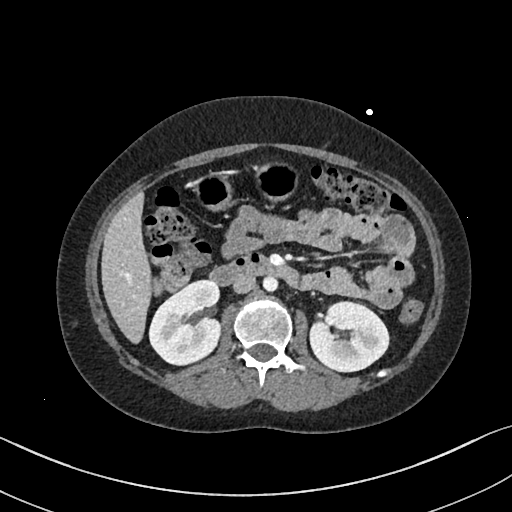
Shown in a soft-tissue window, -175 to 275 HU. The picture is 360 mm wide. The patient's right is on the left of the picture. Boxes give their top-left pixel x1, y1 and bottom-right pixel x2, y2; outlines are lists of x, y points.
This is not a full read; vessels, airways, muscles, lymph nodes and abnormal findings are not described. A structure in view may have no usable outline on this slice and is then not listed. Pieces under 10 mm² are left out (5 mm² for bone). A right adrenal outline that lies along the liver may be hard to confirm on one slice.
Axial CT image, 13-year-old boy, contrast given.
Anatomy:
Spinal canal at outline [260, 343, 268, 344, 274, 348, 275, 352, 271, 358, 266, 360, 259, 360, 248, 353, 248, 350, 253, 345]. The liver is at outline [139, 193, 143, 194, 140, 231, 150, 272, 150, 292, 143, 334, 134, 343, 122, 332, 108, 307, 101, 266, 104, 240, 111, 221]. The stomach is at outline [214, 173, 222, 174, 229, 181, 233, 194, 231, 203, 228, 207, 219, 212, 210, 211, 203, 207, 199, 203, 195, 192, 195, 185, 197, 181, 204, 175]; outline [269, 162, 283, 162, 294, 167, 299, 174, 299, 184, 296, 191, 285, 201, 276, 202, 267, 199, 260, 193, 255, 185, 254, 175, 256, 171, 262, 165]. Duodenum at outline [251, 252, 257, 252, 263, 255, 276, 266, 286, 265, 296, 269, 300, 273, 300, 280, 297, 288, 292, 287, 281, 277, 267, 274, 240, 277, 225, 286, 220, 286, 216, 281, 209, 278, 210, 273, 217, 267]. Small intestine at outline [242, 204, 294, 221, 298, 219, 301, 208, 316, 212, 335, 208, 353, 215, 402, 215, 415, 232, 415, 247, 409, 259, 415, 279, 401, 290, 403, 298, 391, 308, 380, 307, 359, 296, 327, 295, 317, 288, 299, 289, 303, 274, 337, 265, 348, 269, 355, 282, 367, 288, 366, 271, 387, 265, 394, 256, 386, 250, 380, 235, 365, 244, 344, 235, 338, 251, 304, 242, 276, 241, 225, 259, 222, 243]. The large intestine is at outline [163, 185, 170, 185, 177, 190, 180, 198, 179, 209, 194, 224, 196, 234, 211, 243, 213, 253, 210, 263, 195, 269, 189, 280, 175, 292, 165, 290, 154, 297, 152, 279, 160, 268, 150, 261, 149, 243, 142, 231, 142, 222, 147, 215, 154, 212, 153, 192]; outline [318, 163, 347, 170, 356, 176, 379, 184, 403, 198, 407, 203, 407, 209, 405, 212, 392, 210, 385, 210, 381, 213, 354, 212, 351, 205, 338, 199, 328, 205, 322, 200, 322, 191, 312, 182, 309, 174, 310, 167]; outline [408, 299, 418, 300, 422, 302, 423, 308, 417, 320, 405, 324, 401, 322, 398, 318, 404, 302]. Right kidney at outline [198, 280, 215, 283, 219, 297, 212, 306, 198, 310, 182, 323, 193, 327, 203, 318, 211, 317, 220, 325, 219, 339, 215, 348, 201, 359, 186, 365, 171, 364, 150, 343, 150, 324, 154, 314, 164, 302]. Left kidney at outline [340, 301, 353, 302, 367, 308, 382, 321, 388, 333, 388, 344, 383, 353, 369, 365, 354, 371, 339, 371, 329, 367, 316, 356, 310, 345, 310, 329, 317, 322, 326, 324, 335, 340, 351, 338, 350, 331, 332, 320, 328, 314, 328, 308]. The bones are at outline [258, 300, 276, 302, 286, 311, 291, 322, 291, 332, 283, 352, 295, 364, 303, 367, 291, 371, 283, 363, 277, 367, 269, 367, 265, 372, 261, 385, 258, 370, 254, 366, 247, 366, 246, 361, 240, 356, 246, 352, 257, 361, 266, 362, 274, 357, 278, 351, 266, 342, 258, 342, 245, 347, 234, 329, 236, 318, 244, 306]; x1=379 y1=371 x2=384 y2=375. The skin surface is at outline [234, 96, 291, 96, 337, 108, 402, 146, 435, 179, 453, 205, 463, 226, 471, 264, 471, 292, 465, 328, 457, 351, 439, 380, 423, 398, 399, 415, 367, 427, 332, 433, 298, 433, 262, 427, 217, 433, 181, 431, 147, 423, 119, 410, 102, 398, 74, 365, 60, 326, 56, 274, 62, 240, 75, 209, 99, 175, 153, 126, 191, 106].